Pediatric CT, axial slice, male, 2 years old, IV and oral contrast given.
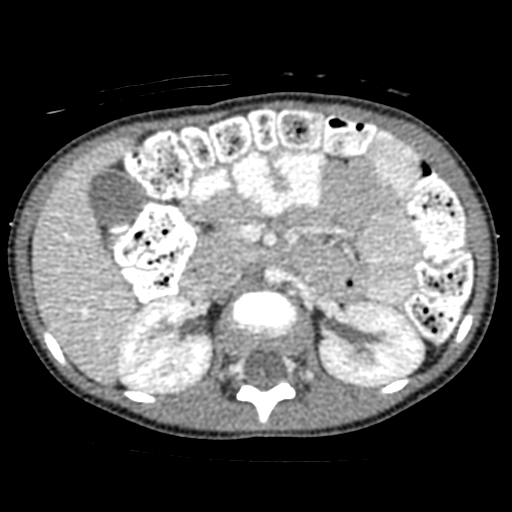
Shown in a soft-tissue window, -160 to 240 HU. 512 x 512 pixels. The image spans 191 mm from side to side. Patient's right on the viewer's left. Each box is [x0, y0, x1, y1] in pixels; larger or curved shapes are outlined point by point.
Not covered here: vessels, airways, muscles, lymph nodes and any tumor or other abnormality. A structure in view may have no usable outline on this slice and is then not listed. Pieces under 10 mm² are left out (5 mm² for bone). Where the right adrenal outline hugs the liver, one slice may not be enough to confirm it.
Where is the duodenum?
Outline 306,240 312,242 316,254 315,263 308,271 297,271 267,263 249,263 202,295 186,295 180,289 180,279 196,248 220,251 237,244 254,244 270,248 282,243.
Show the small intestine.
Outline 380,130 392,132 417,153 415,173 402,194 401,203 421,252 412,263 415,284 397,307 372,298 336,301 318,294 311,287 308,275 316,266 318,254 315,243 307,235 345,232 348,229 345,226 304,224 274,230 260,222 240,222 202,228 180,207 197,169 206,171 216,164 227,165 250,150 264,153 277,146 288,150 321,150 336,158 360,158.
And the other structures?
- Spinal canal: [244, 348, 284, 388]
- Liver: outline 123,136 133,138 111,165 92,169 83,188 88,215 136,304 119,331 115,384 107,386 91,379 69,358 42,320 33,290 31,246 42,209 62,174 87,151
- Gallbladder: outline 100,168 117,170 129,176 141,186 144,193 144,204 132,219 123,223 109,225 96,223 92,219 86,201 86,185 90,174
- Pancreas: [201, 228, 239, 250]
- Large intestine: outline 259,108 331,113 373,124 377,130 365,151 356,157 334,156 323,149 275,145 265,151 249,149 228,163 218,162 207,169 195,168 185,197 176,204 197,236 177,282 179,293 162,295 140,305 105,239 108,227 134,221 147,202 144,186 124,167 122,157 125,151 163,128 205,127; outline 418,156 429,160 461,202 467,216 466,238 475,268 471,295 457,325 440,345 428,342 400,308 416,288 414,264 423,253 403,201 416,174
- Right kidney: outline 169,296 190,299 191,307 179,327 179,336 203,333 211,338 213,355 209,371 199,382 178,392 158,394 129,389 117,375 118,347 124,325 144,306
- Left kidney: outline 358,301 387,304 409,320 425,347 424,358 417,368 394,381 374,387 340,381 323,368 318,351 322,338 337,335 355,342 379,339 372,333 354,328 342,312 344,306
- Bones: [44, 333, 64, 363]; [125, 391, 154, 402]; [226, 360, 243, 375]; [233, 291, 295, 334]; outline 282,382 287,383 293,389 295,394 291,398 284,398 279,400 274,405 267,419 264,422 260,420 256,406 252,402 247,400 240,400 237,398 237,394 243,385 250,385 261,392 266,392; [382, 379, 407, 393]; [456, 315, 471, 341]
- Skin surface: outline 273,90 339,93 392,104 428,122 457,150 487,200 498,245 495,303 477,349 453,378 424,399 379,423 332,436 239,440 184,438 147,429 76,396 56,380 32,348 22,329 12,296 6,267 6,241 26,186 39,168 65,144 120,116